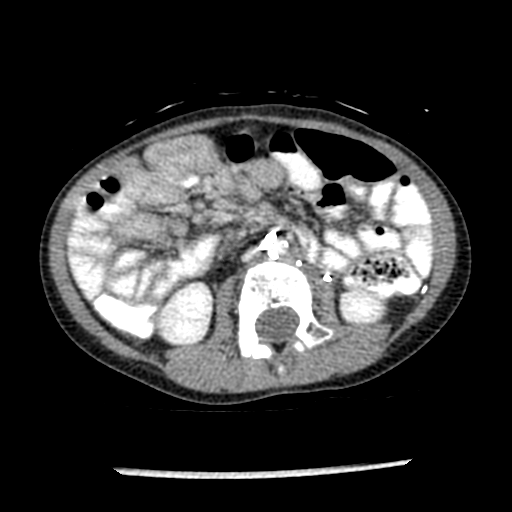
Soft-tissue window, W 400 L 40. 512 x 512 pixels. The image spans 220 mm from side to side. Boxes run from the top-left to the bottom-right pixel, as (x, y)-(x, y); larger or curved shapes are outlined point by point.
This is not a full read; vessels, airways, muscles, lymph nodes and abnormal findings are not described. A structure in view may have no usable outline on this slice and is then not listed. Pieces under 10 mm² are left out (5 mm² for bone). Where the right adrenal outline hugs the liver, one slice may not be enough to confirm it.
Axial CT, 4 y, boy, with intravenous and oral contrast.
Structures:
[{"structure": "small bowel", "location": ["outline (184, 134) (205, 140) (217, 159) (228, 167) (265, 160) (272, 137) (285, 134) (318, 177) (328, 184) (351, 179) (374, 186) (405, 174) (417, 186) (431, 217) (433, 255) (429, 273) (422, 277) (403, 252) (381, 248) (358, 253) (338, 273) (334, 273) (306, 256) (301, 240) (294, 232) (279, 227) (285, 218) (299, 220) (323, 242) (321, 213) (294, 186) (283, 182) (278, 188) (262, 191) (256, 203) (244, 203) (233, 194) (217, 193) (215, 178) (206, 171) (201, 179) (191, 184) (192, 191) (167, 212) (170, 233) (167, 244) (135, 244) (153, 255) (173, 257) (203, 234) (216, 234) (220, 239) (209, 269) (201, 275) (175, 283) (163, 300) (151, 296) (127, 299) (105, 287) (90, 300) (86, 299) (72, 273) (65, 249) (66, 231) (79, 200) (107, 168) (126, 154) (149, 142)"], "area": "area 55.9 cm²"},
{"structure": "large bowel", "location": ["(91, 294)-(160, 339)", "outline (237, 119) (300, 124) (355, 136) (380, 150) (399, 170) (377, 183) (362, 182) (350, 176) (328, 181) (286, 131) (271, 134) (264, 158) (233, 165) (220, 160) (206, 137) (190, 133)", "outline (374, 252) (392, 252) (404, 257) (420, 276) (423, 282) (422, 286) (411, 295) (396, 293) (387, 297) (368, 288) (344, 289) (342, 278) (352, 262) (364, 254)"], "area": "area 20.9 cm²"},
{"structure": "right kidney", "location": ["outline (197, 283) (207, 286) (211, 291) (211, 306) (207, 329) (204, 335) (195, 343) (187, 345) (172, 343) (159, 330) (161, 312) (170, 299) (181, 289)"], "area": "area 4.7 cm²"},
{"structure": "left kidney", "location": ["(340, 291)-(384, 323)"], "area": "area 2.3 cm²"},
{"structure": "bone", "location": ["outline (265, 262) (282, 264) (302, 274) (311, 294) (312, 315) (333, 331) (334, 337) (331, 341) (325, 345) (316, 343) (308, 347) (295, 333) (300, 322) (296, 311) (288, 305) (279, 305) (264, 309) (254, 323) (258, 343) (267, 346) (270, 355) (261, 358) (242, 355) (238, 308) (242, 288) (249, 271)", "(278, 364)-(285, 375)", "(295, 342)-(302, 350)"]},
{"structure": "body surface (skin)", "location": ["outline (273, 101) (314, 106) (351, 118) (408, 148) (441, 179) (461, 211) (470, 246) (469, 278) (452, 315) (415, 353) (367, 382) (340, 390) (282, 395) (237, 405) (204, 405) (172, 397) (86, 353) (66, 334) (54, 316) (40, 274) (42, 229) (61, 189) (96, 156) (164, 118) (204, 106)"]}]